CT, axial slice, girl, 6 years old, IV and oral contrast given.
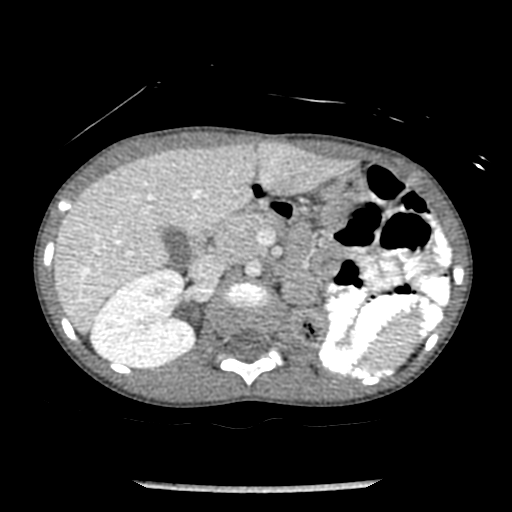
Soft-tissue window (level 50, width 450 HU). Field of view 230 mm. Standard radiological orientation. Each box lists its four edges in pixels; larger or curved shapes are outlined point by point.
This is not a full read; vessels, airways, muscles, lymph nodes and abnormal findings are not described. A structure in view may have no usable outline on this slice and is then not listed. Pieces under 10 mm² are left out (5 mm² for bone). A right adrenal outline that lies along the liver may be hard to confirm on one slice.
On this slice:
- Liver: outline (260, 142) (288, 144) (322, 158) (360, 161) (361, 164) (291, 196) (273, 194) (253, 183) (248, 199) (194, 248) (181, 231) (171, 226) (163, 227) (158, 237) (169, 255) (169, 262) (116, 287) (107, 297) (90, 331) (82, 337) (62, 309) (55, 287) (58, 231) (79, 197) (109, 173) (142, 158) (189, 148); 48.0 cm²
- Right kidney: outline (164, 269) (175, 270) (183, 278) (184, 289) (169, 316) (193, 328) (195, 337) (190, 347) (172, 362) (151, 369) (128, 367) (101, 356) (93, 348) (90, 336) (106, 301) (127, 284); 14.8 cm²
- Gallbladder: left=160, top=228, right=191, bottom=269; 1.8 cm²
- Spinal canal: left=232, top=328, right=264, bottom=362
- Large intestine: left=253, top=184, right=263, bottom=197; left=291, top=309, right=327, bottom=348; left=316, top=171, right=367, bottom=202; 4.9 cm²
- Small intestine: outline (373, 162) (415, 190) (433, 210) (449, 248) (450, 285) (445, 308) (430, 334) (421, 334) (418, 315) (410, 310) (381, 326) (364, 357) (372, 371) (360, 380) (345, 377) (321, 361) (319, 352) (325, 332) (323, 289) (311, 272) (306, 242) (260, 210) (258, 203) (263, 194) (273, 197) (307, 195) (322, 203) (363, 197) (368, 185) (362, 168); 43.5 cm²
- Spleen: left=365, top=312, right=420, bottom=369; 4.3 cm²
- Bones: left=44, top=243, right=54, bottom=265; left=61, top=318, right=75, bottom=339; left=111, top=363, right=129, bottom=373; outline (271, 351) (274, 351) (279, 356) (281, 363) (276, 364) (270, 370) (262, 371) (249, 384) (238, 373) (234, 371) (224, 370) (220, 367) (222, 361) (228, 358) (233, 358) (240, 362) (251, 364) (262, 357) (266, 357); left=228, top=284, right=265, bottom=303; left=362, top=375, right=378, bottom=384; left=427, top=336, right=435, bottom=347; left=454, top=269, right=462, bottom=283
- Skin surface: outline (184, 126) (342, 136) (397, 152) (434, 178) (451, 201) (467, 234) (472, 276) (467, 302) (455, 330) (441, 352) (419, 376) (390, 394) (346, 406) (302, 407) (238, 402) (175, 408) (126, 397) (106, 387) (75, 363) (50, 329) (36, 292) (34, 247) (44, 214) (63, 183) (104, 148) (137, 134)